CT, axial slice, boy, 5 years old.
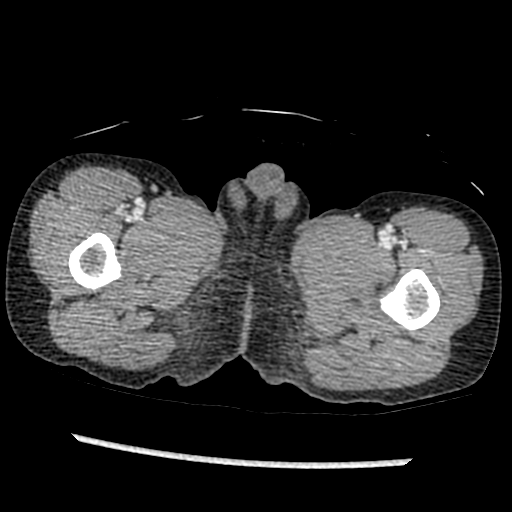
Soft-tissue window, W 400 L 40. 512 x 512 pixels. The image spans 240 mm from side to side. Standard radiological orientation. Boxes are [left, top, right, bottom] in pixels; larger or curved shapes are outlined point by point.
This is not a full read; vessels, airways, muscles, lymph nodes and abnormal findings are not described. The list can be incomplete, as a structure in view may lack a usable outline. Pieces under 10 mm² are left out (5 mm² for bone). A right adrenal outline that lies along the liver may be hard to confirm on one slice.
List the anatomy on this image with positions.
- Right proximal femur: [69, 232, 120, 288]
- Left proximal femur: [382, 268, 439, 328]
- Skin surface: outline 82,152 149,160 167,169 185,188 202,198 213,197 230,181 257,166 271,165 294,182 316,208 323,210 351,206 376,194 392,191 433,194 465,204 488,226 497,246 501,269 499,326 485,367 466,387 428,399 396,405 334,404 293,387 272,383 238,362 191,384 161,381 129,388 38,357 19,340 4,307 1,295 4,257 16,213 31,183 52,163